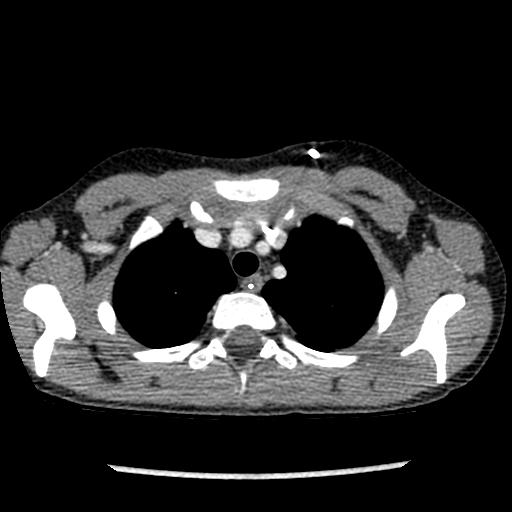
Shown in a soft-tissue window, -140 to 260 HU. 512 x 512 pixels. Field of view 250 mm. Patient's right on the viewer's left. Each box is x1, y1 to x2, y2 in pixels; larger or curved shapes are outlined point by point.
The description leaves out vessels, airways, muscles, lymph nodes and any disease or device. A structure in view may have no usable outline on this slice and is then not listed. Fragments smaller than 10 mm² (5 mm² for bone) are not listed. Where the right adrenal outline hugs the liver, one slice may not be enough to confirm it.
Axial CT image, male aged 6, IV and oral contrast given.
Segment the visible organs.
[{"structure": "right lung", "location": ["outline [173, 226, 190, 232, 203, 248, 218, 250, 227, 259, 235, 285, 216, 297, 205, 312, 198, 331, 190, 339, 168, 347, 151, 347, 139, 341, 118, 318, 114, 291, 132, 253]"]},
{"structure": "spinal canal", "location": ["outline [241, 326, 249, 327, 256, 330, 262, 337, 262, 347, 260, 354, 252, 361, 246, 363, 239, 363, 235, 361, 225, 351, 224, 341, 226, 337, 235, 328]"]},
{"structure": "esophagus", "location": ["x1=240 y1=274 x2=260 y2=292"]},
{"structure": "left lung", "location": ["outline [313, 216, 350, 230, 359, 238, 377, 269, 382, 287, 379, 307, 369, 326, 353, 342, 344, 347, 331, 347, 328, 351, 303, 343, 299, 333, 262, 294, 271, 280, 282, 280, 288, 274, 282, 262, 282, 251, 290, 235]"]},
{"structure": "bones", "location": ["outline [38, 284, 49, 284, 55, 287, 75, 326, 75, 333, 71, 339, 60, 336, 53, 342, 46, 375, 43, 376, 38, 375, 36, 372, 33, 349, 46, 328, 45, 324, 37, 314, 30, 311, 23, 304, 26, 291]", "x1=98 y1=302 x2=114 y2=333", "outline [148, 216, 152, 217, 161, 226, 161, 231, 139, 242, 133, 247, 130, 247, 130, 242, 133, 236, 138, 231]", "outline [188, 343, 193, 343, 197, 345, 181, 361, 143, 362, 135, 355, 137, 352, 153, 349, 172, 348]", "outline [213, 339, 220, 340, 222, 347, 226, 352, 225, 356, 223, 357, 213, 353, 211, 355, 211, 361, 207, 363, 204, 367, 191, 367, 189, 363, 191, 356, 198, 351, 206, 348]", "x1=190 y1=201 x2=212 y2=222", "outline [236, 293, 249, 293, 262, 298, 275, 322, 274, 325, 268, 329, 254, 328, 249, 324, 238, 324, 232, 328, 216, 327, 213, 324, 213, 320, 219, 301, 224, 295]", "outline [258, 179, 276, 180, 278, 182, 278, 190, 272, 197, 266, 200, 258, 199, 256, 201, 240, 201, 228, 199, 223, 196, 218, 192, 215, 184, 217, 181, 220, 180, 249, 181]", "outline [270, 339, 275, 342, 280, 350, 287, 352, 295, 359, 296, 364, 294, 367, 281, 367, 280, 363, 276, 359, 277, 355, 275, 353, 268, 357, 263, 357, 260, 355, 260, 352, 265, 343]", "outline [284, 338, 315, 351, 324, 353, 338, 353, 337, 354, 339, 356, 352, 356, 353, 361, 342, 367, 327, 367, 312, 363, 305, 364, 292, 351, 286, 347, 284, 343]", "x1=338 y1=217 x2=352 y2=225", "outline [390, 291, 393, 292, 396, 300, 395, 315, 391, 323, 384, 330, 379, 331, 379, 314, 385, 296]", "outline [448, 294, 460, 294, 465, 303, 445, 323, 444, 335, 447, 348, 447, 353, 445, 355, 446, 378, 443, 382, 438, 383, 436, 379, 437, 368, 435, 360, 428, 350, 420, 348, 406, 356, 403, 356, 401, 352, 417, 339, 428, 310, 438, 299]"]},
{"structure": "skin surface", "location": ["outline [333, 139, 362, 142, 391, 156, 424, 184, 470, 213, 492, 241, 507, 275, 509, 295, 493, 348, 483, 366, 468, 382, 432, 405, 385, 415, 284, 415, 260, 419, 185, 417, 95, 409, 54, 397, 35, 383, 18, 350, 1, 303, 0, 240, 3, 225, 55, 196, 104, 159, 131, 148, 160, 147, 240, 157, 300, 142]"]}]